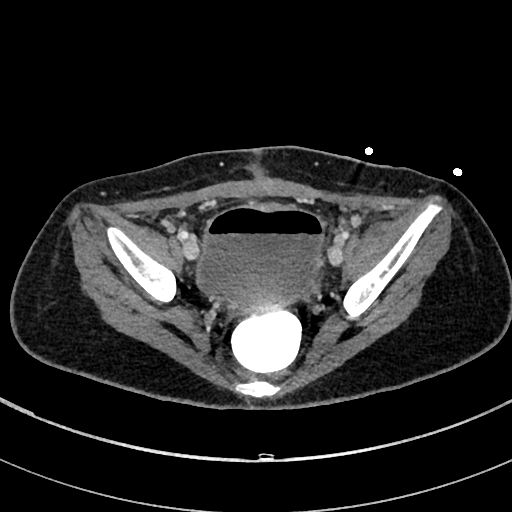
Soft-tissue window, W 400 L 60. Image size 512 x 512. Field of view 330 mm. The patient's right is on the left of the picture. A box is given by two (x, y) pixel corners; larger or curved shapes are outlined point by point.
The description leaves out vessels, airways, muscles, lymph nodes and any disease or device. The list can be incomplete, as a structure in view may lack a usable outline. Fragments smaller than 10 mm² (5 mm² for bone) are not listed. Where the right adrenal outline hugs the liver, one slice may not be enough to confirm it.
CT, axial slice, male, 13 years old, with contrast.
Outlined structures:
| Organ or tissue | Where |
|---|---|
| Bladder | outline (235, 206) (292, 207) (309, 211) (321, 220) (323, 244) (318, 268) (300, 297) (281, 307) (258, 310) (210, 297) (199, 289) (196, 271) (206, 228) (213, 217) |
| Rectum | outline (273, 311) (288, 312) (300, 322) (301, 338) (297, 353) (287, 365) (279, 369) (267, 372) (250, 369) (237, 359) (232, 346) (232, 335) (244, 320) |
| Bone | outline (109, 228) (117, 228) (145, 254) (173, 274) (176, 289) (174, 296) (169, 301) (156, 299) (147, 292) (124, 267) (111, 246) (108, 237); (236, 381)-(279, 396); outline (431, 204) (440, 209) (425, 227) (409, 255) (375, 299) (360, 314) (351, 317) (343, 304) (349, 288) (385, 257) (416, 218) |
| Body surface (skin) | outline (266, 146) (322, 150) (375, 165) (417, 170) (453, 184) (481, 215) (510, 264) (510, 329) (475, 359) (401, 389) (322, 407) (274, 411) (205, 409) (159, 401) (46, 365) (20, 345) (10, 321) (14, 282) (34, 239) (70, 192) (93, 180) (143, 170) (191, 154) |